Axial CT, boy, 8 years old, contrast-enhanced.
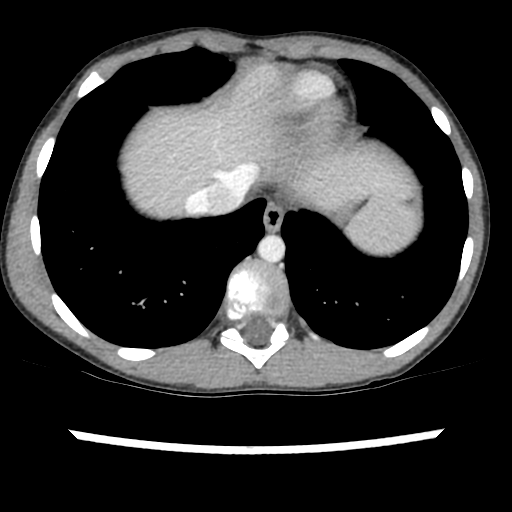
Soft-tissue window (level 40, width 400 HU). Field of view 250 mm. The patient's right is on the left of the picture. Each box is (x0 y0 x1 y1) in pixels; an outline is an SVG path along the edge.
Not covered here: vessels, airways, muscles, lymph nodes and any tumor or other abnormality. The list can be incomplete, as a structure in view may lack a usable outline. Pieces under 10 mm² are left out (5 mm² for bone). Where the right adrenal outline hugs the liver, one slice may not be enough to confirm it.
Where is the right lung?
Outline M191 48H201L223 57L232 64L231 72L222 83L195 99L147 103L112 150L109 177L112 173L125 207L135 217L150 224L227 216L261 199L265 203L261 214L263 234L253 250L227 274L215 314L196 335L180 343L158 347L121 345L87 327L54 287L42 252L38 216L40 185L68 115L85 96L133 62Z with a hole M148 294L150 297L144 310L129 303Z.
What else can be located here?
Spinal canal: outline M258 316L263 318L267 322L271 328V333L269 339L265 343L255 345L246 340L245 329L251 319Z
Left lung: outline M342 60L362 62L392 74L421 101L434 124L451 143L459 163L467 205V230L459 268L446 301L422 327L394 343L378 347H347L315 331L296 308L286 273V242L282 236V225L290 212L305 211L320 216L351 249L368 260L386 262L401 258L426 231L428 185L397 147L372 130L373 122L361 121L354 82L341 65Z
Heart: outline M304 67L325 72L331 78L336 93L349 100V116L343 135L332 148L327 150H308L298 139L290 120L286 86L290 79Z
Esophagus: outline M272 205H278L282 208V217L279 229L276 232L270 233L268 232L264 221V214L266 207Z
Liver: outline M255 65L279 69L289 124L307 152L319 154L356 145L379 146L394 154L409 172L416 186L415 195L399 198L373 194L335 211H322L303 202L288 181L262 180V166L250 158L230 169L214 167L210 171L212 182L186 195L185 216H156L141 209L128 191L122 156L144 119L156 112L209 104L221 97L246 69Z
Spleen: outline M378 195L389 196L417 207L421 217L420 229L408 244L397 251L381 255L358 247L345 231V227L352 217L372 197Z
Stomach: (332 205 358 226)
Bones: (30 218 39 251); (36 139 53 174); outline M53 296L58 297L75 317L84 329V335L74 330L63 320L54 307L52 302Z; (79 73 101 95); (119 348 152 360); outline M280 324L284 326L287 332V338L282 346L259 367L254 365L243 354L225 346L221 341L222 334L225 331L229 329H234L248 347L257 350H262L267 348L271 344L272 334L276 327Z; outline M243 270L249 271L256 275L264 288L259 294L260 307L258 309L247 311L237 318H232L227 312V305L229 301V283L231 278L235 274Z; outline M421 329H425L426 333L415 345L399 355L389 357L385 354V352L389 348Z; (432 108 449 132); (460 239 473 275); (462 169 473 195)
Skin surface: outline M189 27L221 28L247 34L320 31L368 40L410 62L431 83L455 116L475 153L485 181L489 208L487 251L475 289L459 320L429 354L406 372L356 389L328 393L185 395L155 390L110 374L57 343L19 311L1 286V212L24 152L46 114L75 77L104 52L137 38Z